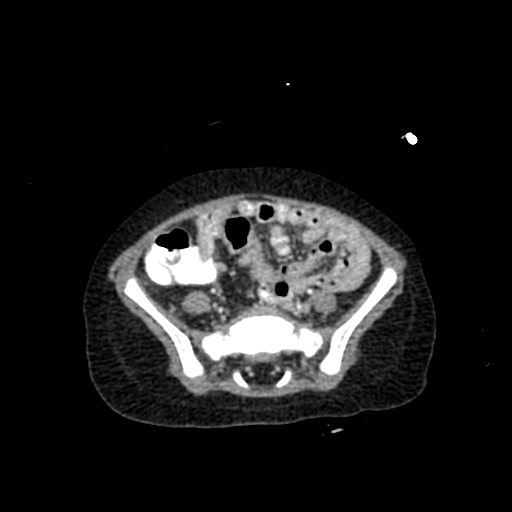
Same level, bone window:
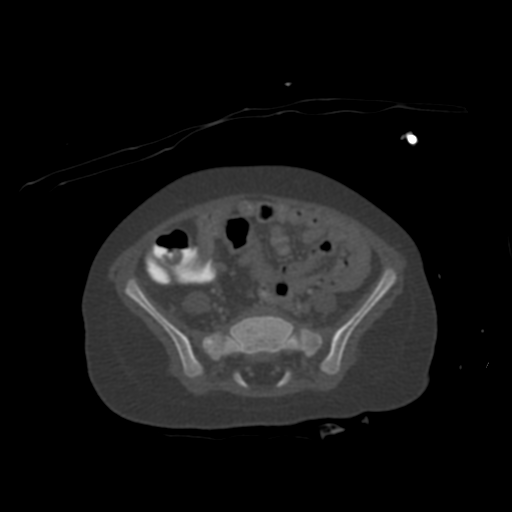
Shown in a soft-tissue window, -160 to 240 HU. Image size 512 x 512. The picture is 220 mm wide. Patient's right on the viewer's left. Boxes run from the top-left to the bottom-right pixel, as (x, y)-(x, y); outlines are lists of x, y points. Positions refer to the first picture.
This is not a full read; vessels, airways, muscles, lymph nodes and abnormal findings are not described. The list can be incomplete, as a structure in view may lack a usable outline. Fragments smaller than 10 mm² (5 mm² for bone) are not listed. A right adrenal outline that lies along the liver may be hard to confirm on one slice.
CT, axial slice, female under 2 years old, IV and oral contrast given.
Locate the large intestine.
Outline (177, 224) (185, 226) (200, 254) (204, 257) (208, 256) (212, 260) (216, 278) (210, 283) (199, 286) (159, 286) (147, 275) (143, 266) (146, 248) (158, 233); outline (234, 214) (246, 215) (251, 220) (267, 259) (273, 266) (277, 268) (285, 262) (293, 276) (302, 275) (307, 281) (309, 289) (296, 299) (296, 305) (292, 311) (263, 299) (251, 275) (226, 249) (220, 235) (220, 224) (226, 217).
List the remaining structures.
- Small intestine: outline (242, 199) (315, 210) (355, 226) (369, 243) (372, 263) (368, 278) (351, 291) (324, 292) (314, 288) (303, 273) (294, 274) (290, 268) (291, 262) (304, 260) (308, 254) (308, 246) (301, 242) (303, 226) (286, 226) (293, 256) (278, 261) (270, 245) (268, 225) (258, 223) (254, 215) (245, 212) (223, 216) (217, 225) (219, 238) (214, 242) (213, 255) (203, 254) (196, 242) (195, 218) (206, 210)
- Skeleton: outline (130, 279) (135, 280) (139, 288) (156, 310) (187, 337) (193, 354) (202, 368) (202, 372) (199, 375) (190, 377) (184, 372) (182, 362) (171, 336) (156, 319) (125, 292) (126, 285); outline (267, 315) (277, 316) (290, 322) (293, 326) (292, 332) (297, 336) (302, 328) (319, 334) (321, 344) (309, 356) (301, 349) (281, 349) (272, 353) (266, 351) (254, 354) (232, 352) (221, 355) (218, 359) (212, 358) (202, 346) (202, 341) (206, 336) (218, 332) (222, 336) (228, 335) (230, 327) (244, 318); outline (387, 268) (394, 271) (396, 276) (395, 281) (352, 330) (342, 353) (339, 369) (332, 374) (323, 371) (321, 369) (321, 364) (330, 351) (331, 339) (335, 331) (362, 306)
- Outer skin contour: outline (246, 166) (292, 167) (332, 179) (382, 211) (409, 237) (423, 267) (436, 320) (427, 378) (414, 398) (393, 408) (340, 418) (277, 425) (186, 428) (151, 425) (130, 419) (111, 408) (100, 396) (88, 369) (83, 317) (86, 283) (100, 249) (124, 219) (176, 180) (209, 169)